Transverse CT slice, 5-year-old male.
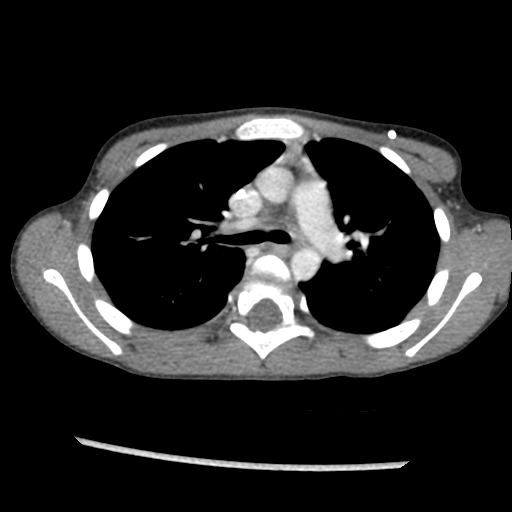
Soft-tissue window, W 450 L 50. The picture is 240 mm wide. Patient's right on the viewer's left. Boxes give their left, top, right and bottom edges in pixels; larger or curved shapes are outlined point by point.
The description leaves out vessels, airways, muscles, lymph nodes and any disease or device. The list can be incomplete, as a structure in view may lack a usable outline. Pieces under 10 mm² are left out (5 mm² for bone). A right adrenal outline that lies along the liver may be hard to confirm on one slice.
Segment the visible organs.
- Spinal canal: left=249, top=299, right=281, bottom=330
- Right lung: outline (204, 137) (217, 140) (269, 139) (275, 142) (273, 162) (230, 197) (218, 221) (223, 240) (245, 254) (245, 271) (228, 295) (224, 307) (209, 321) (177, 331) (150, 329) (126, 316) (102, 289) (90, 248) (92, 226) (114, 186) (127, 174) (170, 146)
- Left lung: outline (325, 138) (354, 142) (380, 154) (415, 184) (433, 215) (439, 239) (433, 275) (422, 296) (404, 317) (380, 331) (360, 333) (323, 324) (310, 311) (300, 288) (300, 284) (310, 280) (324, 262) (351, 262) (354, 256) (348, 246) (351, 241) (362, 250) (369, 244) (367, 232) (356, 228) (348, 233) (339, 227) (327, 182) (308, 155) (307, 144)
- Esophagus: left=262, top=242, right=286, bottom=255
- Skeleton: outline (47, 269) (54, 269) (60, 274) (80, 311) (96, 329) (119, 346) (121, 350) (120, 353) (115, 354) (87, 326) (64, 292) (56, 285) (47, 281) (44, 278) (43, 273); left=77, top=244, right=93, bottom=281; left=89, top=189, right=108, bottom=218; outline (96, 300) (102, 300) (108, 303) (123, 314) (131, 323) (129, 332) (121, 332) (110, 325) (98, 311) (95, 304); left=135, top=144, right=165, bottom=165; left=228, top=296, right=232, bottom=302; outline (251, 282) (260, 282) (280, 288) (281, 292) (292, 300) (294, 322) (298, 326) (308, 328) (312, 335) (301, 334) (292, 337) (276, 346) (262, 358) (251, 346) (230, 329) (233, 323) (238, 323) (244, 325) (252, 332) (266, 333) (283, 325) (282, 312) (279, 306) (269, 297) (263, 297) (257, 301) (245, 314) (239, 312) (238, 297) (245, 286); left=238, top=118, right=302, bottom=140; left=253, top=255, right=288, bottom=280; left=300, top=297, right=307, bottom=311; outline (413, 319) (419, 320) (417, 327) (412, 333) (398, 343) (387, 347) (374, 347) (368, 342) (368, 337); left=381, top=147, right=409, bottom=172; outline (473, 272) (477, 272) (481, 276) (482, 279) (479, 284) (462, 298) (446, 322) (413, 355) (406, 355) (407, 350) (421, 341) (440, 323) (456, 300) (467, 277); left=428, top=270, right=448, bottom=305; left=434, top=208, right=449, bottom=241
- Outer skin contour: outline (248, 107) (298, 108) (356, 120) (409, 126) (447, 142) (458, 156) (463, 188) (469, 199) (480, 208) (510, 220) (510, 300) (498, 316) (469, 344) (426, 365) (375, 377) (297, 381) (150, 378) (83, 355) (51, 335) (29, 311) (12, 278) (12, 249) (24, 225) (40, 211) (75, 193) (102, 147) (122, 129) (160, 116)